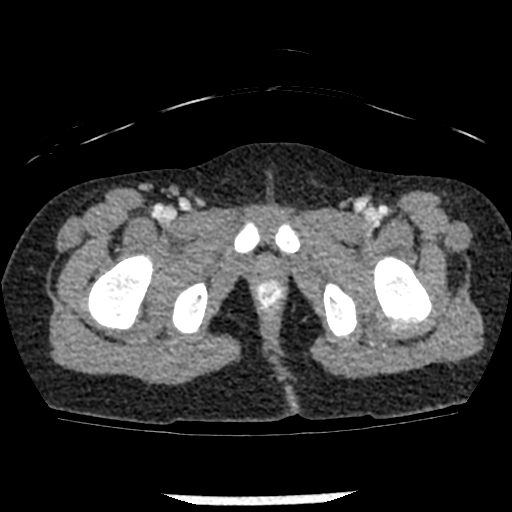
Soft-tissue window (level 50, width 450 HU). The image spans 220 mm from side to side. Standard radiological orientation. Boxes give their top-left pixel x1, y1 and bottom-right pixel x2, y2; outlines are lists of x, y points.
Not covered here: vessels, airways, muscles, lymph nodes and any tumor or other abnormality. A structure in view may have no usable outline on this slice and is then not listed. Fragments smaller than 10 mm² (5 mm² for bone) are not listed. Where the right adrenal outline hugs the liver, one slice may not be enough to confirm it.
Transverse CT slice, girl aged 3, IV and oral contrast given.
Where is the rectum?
Outline [260, 274, 268, 274, 275, 276, 281, 282, 283, 289, 283, 300, 280, 308, 275, 313, 262, 314, 260, 313, 256, 304, 254, 282]; area 1.9 cm².
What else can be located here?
- Upper right femur: outline [133, 256, 146, 257, 152, 266, 151, 277, 135, 319, 124, 328, 100, 323, 89, 310, 90, 291, 102, 275, 121, 261]; area 6.0 cm²
- Upper left femur: outline [385, 258, 394, 258, 407, 265, 428, 295, 431, 310, 423, 320, 416, 323, 396, 322, 388, 318, 383, 312, 374, 286, 374, 271, 376, 264]; area 5.1 cm²
- Remaining bones: outline [198, 283, 202, 283, 205, 286, 208, 296, 204, 316, 196, 331, 185, 333, 180, 331, 174, 325, 172, 319, 174, 304, 178, 296, 183, 291]; x1=234 y1=223 x2=259 y2=252; x1=275 y1=224 x2=300 y2=252; outline [328, 284, 337, 286, 350, 297, 354, 303, 356, 312, 356, 324, 353, 330, 347, 335, 337, 336, 328, 325, 323, 302, 323, 294]
- Body surface (skin): outline [268, 142, 311, 146, 352, 164, 383, 172, 459, 180, 485, 195, 510, 223, 511, 272, 507, 298, 510, 303, 490, 356, 471, 391, 452, 406, 403, 417, 285, 419, 242, 424, 141, 424, 77, 415, 52, 405, 28, 371, 1, 303, 4, 299, 1, 269, 32, 218, 53, 197, 82, 182, 131, 172, 191, 166, 240, 146]